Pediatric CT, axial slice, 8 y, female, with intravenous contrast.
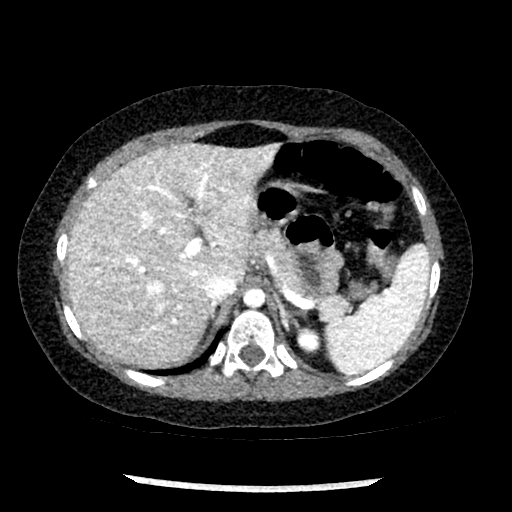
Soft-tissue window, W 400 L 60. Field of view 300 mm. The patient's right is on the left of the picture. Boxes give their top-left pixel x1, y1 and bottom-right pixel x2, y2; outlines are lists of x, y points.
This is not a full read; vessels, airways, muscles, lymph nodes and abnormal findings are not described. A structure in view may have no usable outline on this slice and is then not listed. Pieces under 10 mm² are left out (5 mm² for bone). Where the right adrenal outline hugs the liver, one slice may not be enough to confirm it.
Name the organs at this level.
Liver, right lung, stomach, duodenum, pancreas, large bowel, left adrenal, small bowel, left kidney and spleen.
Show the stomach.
Outline [274, 181, 294, 186, 300, 192, 302, 202, 299, 211, 294, 216, 279, 225, 272, 226, 266, 225, 257, 219, 254, 213, 254, 197, 256, 190, 260, 186].
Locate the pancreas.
Outline [271, 228, 277, 229, 283, 236, 295, 259, 303, 284, 313, 298, 312, 300, 295, 291, 283, 287, 276, 282, 274, 276, 276, 262, 274, 258, 271, 254, 263, 251, 255, 244, 256, 235, 263, 230]; outline [327, 294, 337, 294, 345, 298, 351, 304, 351, 307, 348, 312, 345, 314, 336, 315, 324, 321, 320, 316, 319, 308, 322, 298].
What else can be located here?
Liver: outline [276, 142, 280, 143, 273, 161, 258, 179, 253, 194, 252, 240, 245, 275, 239, 286, 214, 307, 190, 358, 170, 367, 143, 368, 118, 363, 99, 353, 78, 324, 66, 277, 67, 246, 72, 227, 93, 190, 125, 163, 162, 146, 197, 143, 245, 149]
Right lung: outline [214, 343, 215, 345, 212, 351, 206, 357, 205, 360, 201, 363, 196, 363, 197, 360, 200, 359]
Duodenum: x1=254 y1=218 x2=267 y2=233
Large bowel: outline [306, 138, 335, 138, 347, 142, 377, 160, 404, 186, 393, 220, 393, 238, 399, 255, 389, 284, 358, 302, 345, 297, 340, 288, 352, 278, 367, 280, 376, 277, 367, 265, 364, 253, 367, 244, 365, 229, 377, 214, 306, 178, 272, 170, 276, 153, 284, 142]
Left adrenal: outline [278, 298, 280, 299, 282, 305, 295, 317, 299, 324, 299, 326, 297, 326, 290, 320, 289, 330, 287, 333, 282, 325, 280, 311, 276, 302]
Small bowel: outline [304, 213, 319, 214, 329, 222, 337, 248, 346, 258, 339, 272, 337, 290, 325, 293, 318, 299, 314, 298, 306, 287, 296, 257, 284, 235, 285, 226, 293, 218]
Left kidney: outline [303, 327, 310, 328, 317, 332, 319, 335, 322, 343, 321, 348, 318, 352, 314, 354, 308, 354, 304, 352, 298, 344, 296, 339, 296, 331, 299, 328]
Spleen: outline [416, 242, 427, 246, 430, 275, 425, 301, 415, 326, 404, 343, 381, 363, 359, 375, 342, 374, 326, 349, 326, 324, 338, 316, 352, 315, 369, 296, 388, 288, 400, 255]
Bone: x1=56 y1=234 x2=67 y2=260; x1=64 y1=306 x2=81 y2=337; x1=88 y1=178 x2=96 y2=187; outline [128, 370, 161, 379, 163, 383, 156, 386, 148, 386, 141, 384, 132, 379, 127, 374]; x1=211 y1=343 x2=225 y2=364; outline [250, 310, 259, 312, 267, 318, 273, 332, 273, 352, 276, 352, 277, 346, 283, 345, 296, 363, 295, 368, 286, 365, 278, 358, 277, 360, 283, 367, 279, 375, 273, 376, 263, 368, 254, 370, 253, 368, 265, 357, 265, 352, 256, 343, 246, 343, 239, 349, 237, 355, 249, 369, 236, 368, 229, 376, 224, 373, 228, 353, 228, 336, 232, 325, 238, 316]; outline [387, 361, 392, 361, 391, 365, 381, 375, 376, 378, 358, 385, 348, 384, 348, 382, 351, 380, 361, 377, 375, 367]; x1=413 y1=188 x2=425 y2=214; x1=429 y1=263 x2=439 y2=296
Body surface (skin): outline [266, 84, 341, 92, 394, 118, 422, 146, 457, 200, 471, 243, 471, 288, 453, 338, 427, 374, 405, 393, 370, 411, 324, 425, 188, 429, 116, 413, 90, 401, 75, 391, 53, 367, 30, 329, 20, 300, 17, 275, 20, 239, 40, 192, 62, 156, 83, 133, 134, 102, 187, 86]